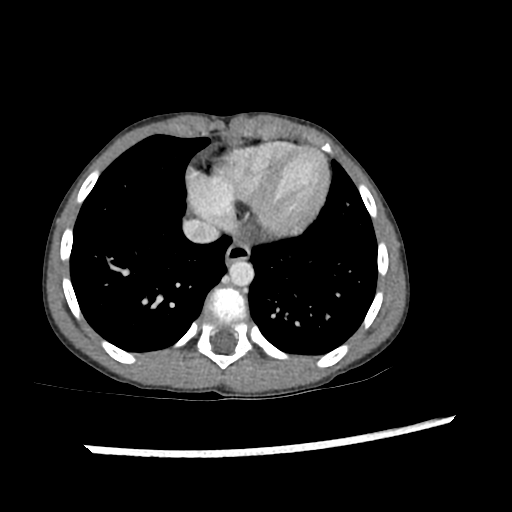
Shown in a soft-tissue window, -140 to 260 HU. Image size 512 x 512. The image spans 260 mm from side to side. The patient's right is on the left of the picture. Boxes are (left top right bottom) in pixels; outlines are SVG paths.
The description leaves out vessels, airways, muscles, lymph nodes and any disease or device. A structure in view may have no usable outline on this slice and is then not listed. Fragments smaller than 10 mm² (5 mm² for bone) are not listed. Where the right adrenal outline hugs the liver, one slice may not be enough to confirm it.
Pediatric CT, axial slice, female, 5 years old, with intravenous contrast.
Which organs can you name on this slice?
Spinal canal, right lung, left lung, heart and esophagus.
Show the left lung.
Outline M334 161L355 186L371 220L377 245L375 291L358 327L342 343L323 353H290L271 343L252 318L248 294L256 273L250 258L253 248L296 238L314 222L330 190Z; 39.7 cm².
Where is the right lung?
Outline M158 134L208 140L189 158L183 172L185 203L181 231L194 244H211L225 236L230 243L223 254L225 272L205 294L201 310L187 330L166 347L129 351L103 337L84 316L72 284L70 256L80 209L102 173L127 150Z with a hole M105 253L115 258L113 263L127 266L132 273L124 277L110 270L103 256Z with a hole M160 291L164 294L163 302L154 310L148 306L142 310L140 299L147 293L151 302Z; 57.6 cm².
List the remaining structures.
- Spinal canal: outline M223 328L229 329L233 333L237 341L233 349L229 352L216 351L210 343V338Z
- Heart: outline M278 141L314 147L327 161L328 185L324 199L303 230L251 242L192 212L186 186L190 164L208 168L232 148Z; 28.6 cm²
- Esophagus: outline M236 241L245 244L249 248V256L244 260H237L227 265L225 262L226 252L229 246Z; 1.1 cm²
- Bones: (60 229 72 259); (63 279 79 317); (77 172 97 201); (102 342 134 363); outline M194 323L197 326L195 333L182 345H176Z; outline M239 324H245L247 327L245 335L251 347L243 355L228 364L224 368L220 367L211 358L199 350L198 342L202 335L203 326L209 325L212 326L209 335L210 350L216 355H233L235 353V347L238 342V333L235 327Z; outline M221 289L234 290L241 297L244 305L242 317L232 318L229 321H227L225 319H221L215 313L213 296L216 291Z; outline M254 326L270 344L282 352L286 357L282 359L274 357L268 354L259 344L255 342L251 336V330Z; (318 346 347 367); (322 144 330 151); (360 185 376 216); (364 293 382 327); (378 243 388 274)
- Skin surface: outline M180 112L216 115L270 112L301 118L330 133L362 168L393 216L408 271L409 300L405 319L382 351L311 391L266 399H234L133 387L98 371L63 344L48 320L42 290L46 244L62 201L84 169L118 134L142 120Z